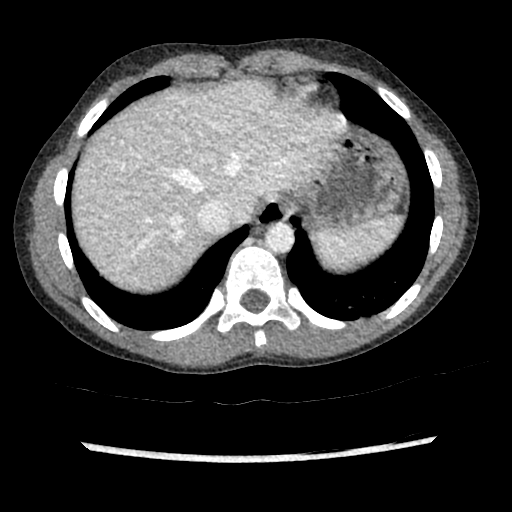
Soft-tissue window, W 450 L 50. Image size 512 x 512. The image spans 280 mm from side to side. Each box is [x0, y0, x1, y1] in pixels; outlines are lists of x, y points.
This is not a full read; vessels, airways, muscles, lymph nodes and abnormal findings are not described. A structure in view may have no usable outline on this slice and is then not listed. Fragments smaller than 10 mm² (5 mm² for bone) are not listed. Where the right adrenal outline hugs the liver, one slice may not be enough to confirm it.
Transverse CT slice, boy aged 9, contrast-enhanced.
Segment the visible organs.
Spinal canal: [241, 288, 269, 312]
Right lung: outline 244,226 247,234 229,254 223,274 204,307 190,321 161,329 139,329 111,317 87,291 76,268 68,237 70,228 77,247 99,278 126,294 146,298 176,289 215,244; outline 156,77 165,77 167,84 160,89 144,93 141,96 131,100 120,109 118,109 99,126 97,125 99,118 121,94 123,94 129,88 143,80
Left lung: outline 331,73 348,76 364,84 403,119 423,155 433,189 433,220 427,252 417,276 384,309 366,315 358,313 354,319 337,319 317,311 308,304 300,288 290,278 286,262 296,243 297,231 304,232 313,259 322,272 337,278 355,276 385,256 404,232 410,216 412,187 406,164 392,141 346,115 342,97 330,78
Heart: [281, 74, 337, 111]
Esophagus: [253, 193, 290, 226]
Liver: outline 237,78 271,80 288,103 316,112 338,110 346,125 332,138 320,167 307,182 292,189 290,195 273,190 263,193 256,201 250,218 210,244 174,285 156,293 136,293 117,287 87,257 72,224 72,188 86,142 108,120 144,96 172,87 207,88
Spleen: outline 393,213 405,214 406,219 393,242 380,255 362,267 345,274 332,273 322,267 313,248 311,237 313,232 349,228
Stomach: outline 347,128 366,134 390,151 402,175 401,199 394,209 352,225 306,230 295,190 315,177 333,140
Bones: [53, 168, 67, 205]; [58, 233, 72, 268]; outline 102,100 106,101 105,108 90,128 81,136 79,135 78,129 82,120 86,114 97,103; outline 85,297 91,300 108,317 117,328 117,331 113,331 102,325 87,311 82,302 82,299; outline 248,246 261,248 273,256 279,267 286,302 289,290 294,288 315,312 342,322 344,326 338,329 317,326 289,303 289,308 299,319 299,324 294,329 278,319 269,319 261,325 236,322 222,332 218,329 218,324 226,308 224,305 186,336 169,341 152,337 157,332 178,328 195,320 207,308 216,289 221,292 226,303 226,282 232,259 with a hole 250,287 258,287 270,297 270,302 258,314 247,311 239,304 240,296; [255, 330, 266, 346]; outline 379,88 383,88 397,97 407,108 409,112 409,117 406,118 402,116 391,107 381,96 378,89; outline 416,284 419,285 420,288 413,300 397,315 392,318 387,318 386,315 391,308 412,286; outline 426,150 430,150 433,152 441,168 442,179 438,187 434,184 430,175 430,171 426,162; [430, 216, 443, 252]
Skin surface: outline 284,38 332,40 362,50 389,69 435,112 453,134 473,171 479,202 473,246 453,284 423,318 405,331 365,352 320,365 254,365 217,373 177,373 104,353 77,338 34,297 16,253 16,204 28,170 42,146 93,80 130,52 174,42 245,44